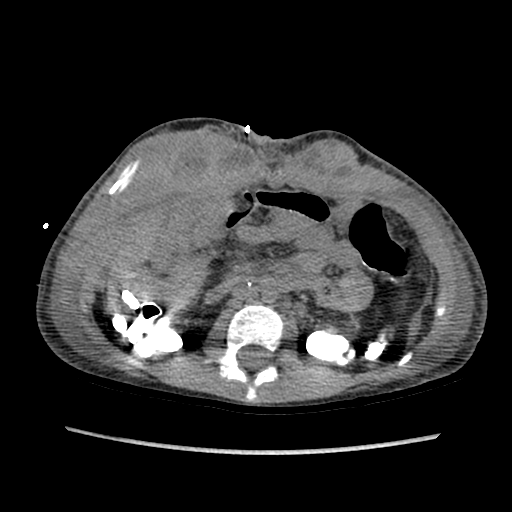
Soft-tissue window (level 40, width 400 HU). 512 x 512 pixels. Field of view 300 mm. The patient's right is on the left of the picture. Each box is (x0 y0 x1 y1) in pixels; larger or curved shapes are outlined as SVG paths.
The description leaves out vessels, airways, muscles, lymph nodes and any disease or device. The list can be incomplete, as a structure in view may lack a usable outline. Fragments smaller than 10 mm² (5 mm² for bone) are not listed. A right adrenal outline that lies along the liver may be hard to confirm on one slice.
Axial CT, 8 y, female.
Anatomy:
Liver at outline M158 214V227L151 246L127 278L123 285L119 302L115 306L109 307L107 299V271L112 259L136 230Z; 6.8 cm². The large intestine is at outline M144 301H153L163 309L165 315L183 340V347L180 350L164 352L149 359H143L129 345L119 343L118 333L111 325L112 316L115 313L131 315Z; outline M244 190H304L314 192L322 196L329 205L331 210L330 217L326 222H318L289 209L259 205L240 224L228 230L224 227L226 217L230 211L243 203L242 193Z; outline M317 329L344 335L352 344L355 350V357L345 365H338L331 361L310 355L305 348V341L307 336L312 331Z; outline M368 202H375L383 208L390 235L408 253L406 264L408 278L404 284L393 282L387 275L367 268L348 239L347 229L352 215Z; outline M388 323H391L395 327V333L392 341L382 350L377 358L372 360L366 358L364 356L365 349Z; 34.6 cm². The small intestine is at outline M234 188L239 189L241 200L226 210L221 223L223 232L200 237L188 250L212 268L209 280L191 307L180 312L170 311L155 297H142L128 285L154 246L163 217L170 210L188 200Z; outline M346 199L362 201L348 216L344 236L356 253L360 267L373 283V299L363 311H331L319 305L308 289L279 291L257 284L256 267L261 262L292 256L298 250L285 239H240L244 225L276 228L279 210L325 225L332 219L336 207Z; 51.0 cm². Duodenum: outline M235 274H249L252 278L249 280L240 281L217 301L209 304L204 302L206 294L212 287L225 278Z; 2.0 cm². The spinal canal is at outline M251 344L261 346L267 351L268 362L265 366L260 369L247 368L242 365L238 359L237 352L242 347Z. The spleen is at outline M403 290H407L409 292V302L404 314L398 320L395 314V307L398 297Z; 1.1 cm². Bones at outline M247 306H263L274 312L281 321V332L272 350L263 343L260 344L254 340L245 343L237 350L235 353L237 367L245 376V380L242 381L230 379L222 375L221 367L223 364L220 360L228 349L229 329L232 320L238 312Z; (247 389 254 398); (255 367 276 385); (400 355 409 364). Skin surface at outline M194 116L233 122L278 139L316 130L339 132L422 186L447 211L469 243L485 283V325L463 366L436 381L386 395L313 407L262 409L141 389L89 375L65 363L44 340L36 316L40 275L54 239L88 189L133 140L159 124Z.